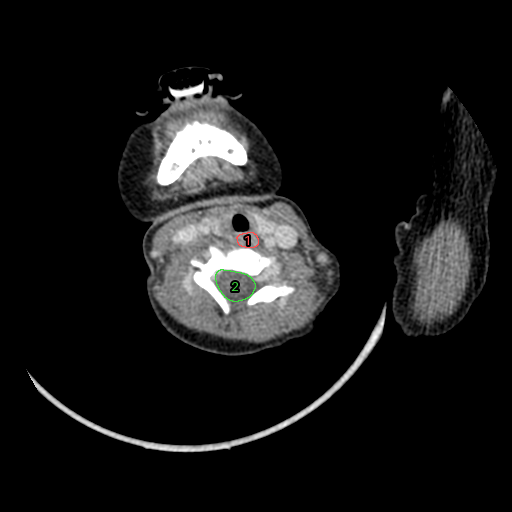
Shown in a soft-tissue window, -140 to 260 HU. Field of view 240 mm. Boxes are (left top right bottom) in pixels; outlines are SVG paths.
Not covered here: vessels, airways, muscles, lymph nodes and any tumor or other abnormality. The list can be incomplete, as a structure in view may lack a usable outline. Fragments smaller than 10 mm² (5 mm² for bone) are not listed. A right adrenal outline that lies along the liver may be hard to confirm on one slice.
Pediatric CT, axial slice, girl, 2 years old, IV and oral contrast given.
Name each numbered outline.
1: esophagus
2: spinal canal
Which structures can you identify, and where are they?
- Spinal canal: (215 269 255 301)
- Esophagus: (236 232 258 247)
- Bones: outline M196 122L213 126L230 134L245 150V162L236 165L218 156H200L177 179L168 184L160 183L157 175L171 143L179 132Z; outline M211 247L216 248L225 256L235 249H250L271 260V262L257 275H250L233 269H220L214 273L210 278V281L226 301L228 307L226 312L215 299L193 279V275L202 270L200 267L193 265L191 261L195 260L202 264L207 263L211 257L209 255Z; outline M269 285H274L276 287L285 285L292 288L293 290L285 296L276 297L270 302L257 301L254 304L248 303V300L253 294L261 288Z
- Skin surface: outline M224 99L266 138L278 160L286 194L335 258L339 269L337 289L308 332L281 345L244 355H224L194 347L173 335L159 320L148 295L142 228L125 205L118 186V167L124 147L139 126L167 106L182 109L197 104H217Z; outline M443 94L452 96L465 110L493 164L495 181L489 212V264L479 294L458 323L442 333L416 336L404 331L393 316L395 238L399 226L430 182L436 109Z